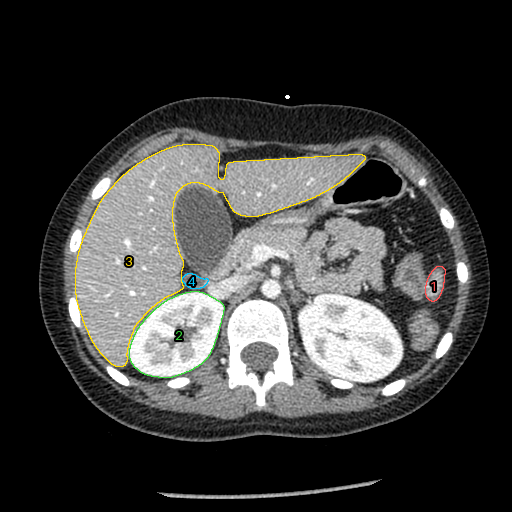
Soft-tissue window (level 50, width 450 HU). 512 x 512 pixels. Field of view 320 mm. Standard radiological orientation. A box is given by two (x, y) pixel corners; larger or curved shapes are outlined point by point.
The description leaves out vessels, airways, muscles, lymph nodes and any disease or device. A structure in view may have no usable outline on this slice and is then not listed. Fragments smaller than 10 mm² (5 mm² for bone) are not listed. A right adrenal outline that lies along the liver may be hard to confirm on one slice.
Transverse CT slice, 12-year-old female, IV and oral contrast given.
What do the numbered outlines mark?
1: spleen
2: right kidney
3: liver
4: duodenum
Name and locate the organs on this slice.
Liver: outline (182, 144) (214, 146) (219, 152) (218, 176) (221, 179) (226, 164) (233, 161) (348, 154) (362, 154) (365, 159) (343, 180) (319, 195) (258, 216) (234, 212) (223, 193) (207, 185) (198, 182) (184, 185) (176, 193) (172, 208) (174, 234) (183, 260) (183, 288) (158, 302) (136, 324) (127, 348) (127, 361) (123, 366) (115, 366) (92, 342) (78, 308) (75, 267) (80, 244) (99, 202) (123, 174) (145, 158)
Right kidney: outline (190, 291) (208, 294) (224, 306) (210, 354) (198, 366) (172, 377) (140, 372) (129, 358) (130, 344) (137, 328) (161, 303)
Gallbladder: outline (193, 184) (206, 186) (219, 196) (232, 226) (229, 248) (220, 262) (205, 276) (198, 274) (184, 258) (174, 225) (176, 198) (185, 187)
Duodenum: (182, 273)-(208, 288)
Pancreas: outline (253, 225) (265, 229) (294, 226) (304, 227) (307, 229) (307, 235) (292, 253) (284, 249) (271, 247) (263, 242) (256, 242) (251, 246) (251, 260) (247, 263) (246, 267) (237, 266) (229, 275) (215, 281) (211, 280) (208, 276) (224, 259) (234, 238) (243, 229)
Spinal canal: (239, 340)-(279, 371)
Stomach: outline (372, 157) (389, 162) (401, 172) (406, 183) (405, 191) (401, 196) (376, 203) (335, 208) (308, 226) (263, 227) (260, 225) (264, 218) (272, 214) (311, 205)
Small intestine: outline (331, 216) (349, 218) (384, 232) (387, 251) (381, 260) (384, 282) (381, 289) (366, 282) (357, 294) (335, 291) (309, 293) (300, 286) (292, 266) (292, 257) (309, 235) (321, 229)
Left kidney: outline (320, 293) (342, 294) (367, 301) (391, 320) (403, 340) (404, 352) (390, 373) (373, 382) (359, 383) (330, 374) (309, 358) (302, 342) (297, 313)
Large intestine: (394, 251)-(425, 300); (406, 309)-(441, 352)
Spleen: (425, 266)-(445, 301)
Bones: (68, 297)-(80, 326); (69, 229)-(82, 252); (92, 178)-(110, 199); (107, 366)-(129, 385); (167, 377)-(189, 388); outline (250, 300) (269, 302) (282, 313) (288, 332) (287, 342) (292, 366) (293, 383) (291, 385) (285, 382) (275, 383) (265, 392) (265, 404) (262, 406) (256, 403) (256, 393) (248, 385) (237, 385) (232, 388) (228, 385) (230, 349) (228, 322) (235, 309) with a hole (254, 341) (267, 342) (278, 351) (278, 357) (273, 363) (274, 371) (269, 371) (265, 375) (261, 386) (254, 374) (245, 373) (246, 365) (240, 359) (243, 347); (331, 378)-(352, 388); (382, 379)-(405, 395); (436, 333)-(452, 357); (440, 208)-(454, 228); (457, 262)-(467, 282)
Skin surface: outline (204, 96) (285, 104) (337, 104) (378, 112) (413, 134) (455, 181) (471, 207) (483, 237) (489, 266) (489, 301) (483, 327) (468, 356) (441, 389) (418, 409) (391, 423) (341, 437) (253, 435) (226, 441) (178, 441) (138, 431) (115, 421) (76, 384) (52, 343) (40, 306) (40, 259) (52, 215) (76, 176) (120, 132) (156, 108)